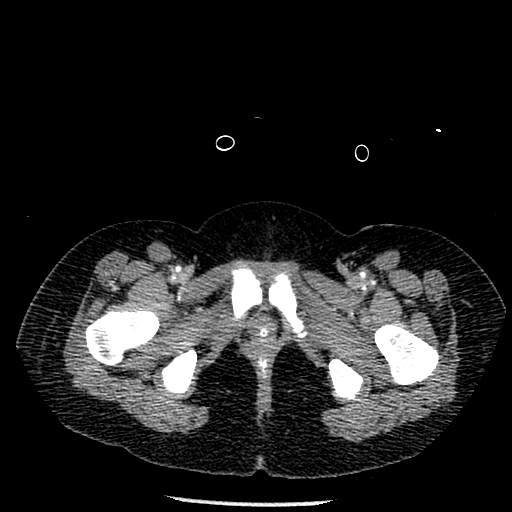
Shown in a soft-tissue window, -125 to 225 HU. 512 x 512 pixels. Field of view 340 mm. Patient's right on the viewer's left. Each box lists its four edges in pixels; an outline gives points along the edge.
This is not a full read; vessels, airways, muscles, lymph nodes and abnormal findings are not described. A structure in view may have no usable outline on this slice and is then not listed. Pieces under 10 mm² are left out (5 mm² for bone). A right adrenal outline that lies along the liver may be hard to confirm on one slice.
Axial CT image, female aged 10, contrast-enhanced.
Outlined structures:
The urinary bladder is at left=249, top=314, right=277, bottom=345. The rectum is at left=256, top=354, right=270, bottom=379. The right proximal femur is at outline (136, 311) (151, 312) (156, 317) (158, 327) (152, 337) (143, 343) (126, 348) (122, 352) (121, 360) (114, 365) (109, 365) (96, 359) (88, 348) (87, 328) (110, 312). Left proximal femur at left=375, top=325, right=437, bottom=384. Other bones: left=162, top=350, right=196, bottom=392; left=232, top=268, right=261, bottom=317; outline (279, 274) (283, 274) (286, 277) (295, 298) (296, 316) (301, 321) (303, 327) (301, 331) (305, 333) (301, 337) (294, 330) (294, 328) (283, 312) (269, 300) (269, 289) (277, 281) (276, 277); left=328, top=359, right=362, bottom=399. The skin surface is at outline (254, 201) (278, 201) (298, 206) (344, 232) (375, 224) (401, 224) (431, 230) (463, 249) (495, 286) (503, 302) (503, 318) (485, 368) (452, 419) (414, 455) (380, 469) (329, 479) (289, 479) (261, 473) (247, 477) (205, 475) (153, 465) (121, 449) (88, 439) (68, 428) (42, 396) (20, 354) (18, 332) (38, 288) (74, 245) (93, 232) (120, 222) (166, 220) (193, 227) (222, 210).